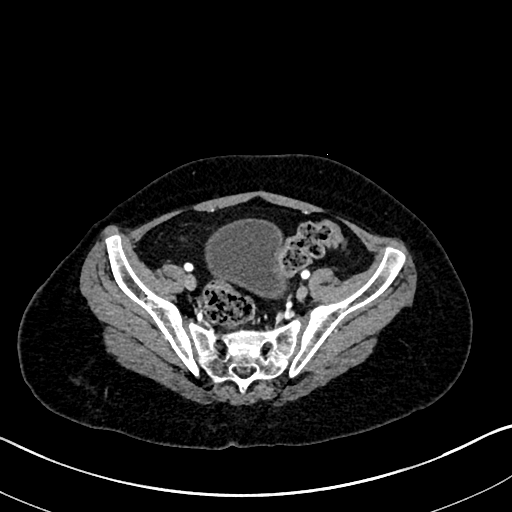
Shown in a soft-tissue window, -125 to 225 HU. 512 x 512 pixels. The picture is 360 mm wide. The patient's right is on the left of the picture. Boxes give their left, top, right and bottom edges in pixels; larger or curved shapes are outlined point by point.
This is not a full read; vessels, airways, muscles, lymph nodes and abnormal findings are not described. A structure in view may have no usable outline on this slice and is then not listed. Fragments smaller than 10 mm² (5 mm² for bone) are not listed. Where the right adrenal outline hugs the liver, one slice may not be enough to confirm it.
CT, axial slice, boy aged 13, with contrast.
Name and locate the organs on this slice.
Rectum: outline (214, 279) (220, 279) (226, 282) (240, 294) (249, 296) (252, 299) (254, 303) (254, 312) (249, 321) (238, 325) (228, 326) (214, 323) (205, 316) (203, 310) (203, 290) (204, 286). The urinary bladder is at outline (245, 218) (271, 222) (281, 232) (282, 241) (277, 251) (277, 263) (285, 285) (282, 293) (276, 298) (262, 296) (218, 277) (208, 267) (204, 254) (208, 238) (220, 227). Large intestine: outline (324, 218) (338, 224) (344, 239) (334, 249) (326, 247) (324, 255) (313, 257) (310, 264) (299, 270) (292, 277) (286, 277) (282, 272) (278, 260) (280, 248) (289, 236) (297, 232) (297, 228) (301, 223) (306, 221) (314, 222). Skeleton at outline (114, 235) (119, 236) (125, 258) (138, 279) (151, 292) (177, 308) (181, 318) (181, 326) (190, 343) (197, 375) (182, 361) (151, 315) (129, 297) (115, 280) (106, 243) (106, 239); outline (295, 320) (299, 322) (299, 330) (293, 350) (286, 358) (285, 367) (273, 377) (252, 380) (242, 391) (232, 379) (214, 381) (202, 367) (201, 357) (189, 326) (194, 324) (205, 330) (227, 335) (241, 331) (261, 334) (286, 326) with a hole (218, 339) (228, 346) (224, 356) (213, 346) (213, 342) with a hole (268, 340) (274, 345) (268, 352) (267, 359) (264, 360) (259, 348) with a hole (232, 364) (253, 366) (257, 370) (243, 380) (231, 371); outline (389, 247) (399, 250) (404, 255) (403, 263) (389, 285) (371, 301) (347, 313) (303, 367) (291, 376) (290, 367) (302, 346) (302, 336) (309, 323) (312, 311) (322, 305) (340, 302) (360, 289) (375, 273) (386, 249). Outer skin contour: outline (232, 154) (307, 154) (334, 160) (380, 186) (433, 233) (465, 290) (472, 318) (467, 359) (455, 382) (440, 398) (371, 431) (314, 445) (190, 449) (156, 445) (75, 423) (49, 410) (35, 397) (20, 370) (17, 339) (24, 311) (39, 286) (96, 222) (147, 184) (188, 162).